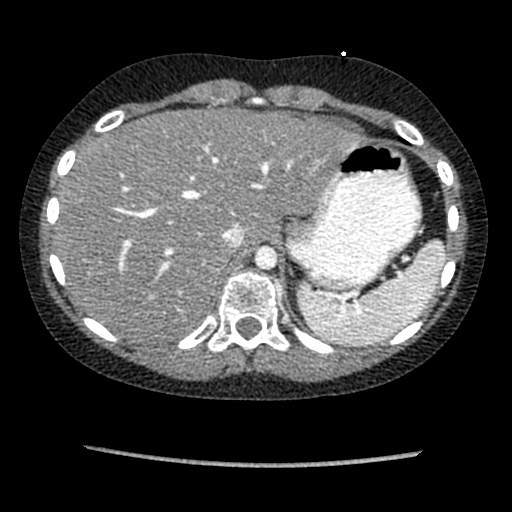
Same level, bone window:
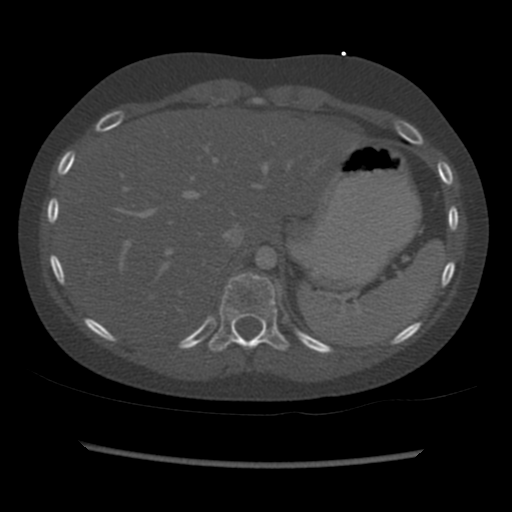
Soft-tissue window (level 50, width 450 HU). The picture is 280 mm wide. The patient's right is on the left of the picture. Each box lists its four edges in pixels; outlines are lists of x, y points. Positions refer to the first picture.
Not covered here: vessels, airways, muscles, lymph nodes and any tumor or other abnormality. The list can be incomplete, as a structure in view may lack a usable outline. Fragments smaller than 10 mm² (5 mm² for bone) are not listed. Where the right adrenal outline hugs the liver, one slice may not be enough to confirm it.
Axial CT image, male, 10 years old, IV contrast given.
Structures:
Liver at outline (196, 109) (239, 109) (280, 114) (358, 143) (337, 158) (317, 203) (310, 211) (285, 215) (275, 234) (250, 243) (228, 261) (207, 312) (194, 328) (167, 342) (124, 337) (88, 315) (70, 290) (55, 241) (63, 185) (83, 150) (104, 134) (154, 114). Vertebral canal: left=237, top=318, right=260, bottom=337. Stomach at outline (366, 144) (393, 148) (406, 160) (421, 205) (419, 228) (408, 245) (370, 282) (352, 289) (323, 287) (309, 278) (290, 257) (284, 242) (284, 227) (289, 220) (305, 220) (313, 214) (340, 158) (350, 149). Left adrenal at left=287, top=263, right=295, bottom=276. Spleen at outline (433, 238) (439, 239) (445, 250) (435, 286) (419, 313) (392, 336) (373, 345) (341, 346) (326, 343) (308, 325) (297, 301) (296, 287) (300, 280) (305, 280) (322, 296) (353, 300) (403, 272) (422, 246). Bone at left=46, top=198, right=59, bottom=223; left=49, top=255, right=64, bottom=284; left=57, top=151, right=75, bottom=175; left=84, top=318, right=116, bottom=341; left=95, top=110, right=123, bottom=131; outline (249, 272) (257, 275) (275, 290) (274, 306) (277, 309) (275, 322) (278, 331) (289, 345) (280, 350) (265, 342) (250, 348) (232, 342) (220, 351) (213, 351) (208, 347) (211, 339) (207, 338) (201, 344) (181, 348) (180, 342) (198, 328) (209, 315) (213, 316) (217, 323) (213, 332) (215, 334) (218, 331) (221, 319) (219, 302) (228, 279) with a hole (247, 315) (257, 318) (262, 326) (258, 334) (249, 340) (245, 340) (235, 329) (235, 323); left=281, top=314, right=292, bottom=325; outline (297, 331) (306, 333) (313, 338) (327, 344) (332, 350) (327, 353) (320, 353) (310, 349) (299, 339) (296, 334); left=390, top=322, right=421, bottom=344; outline (397, 121) (406, 122) (415, 128) (421, 136) (423, 141) (422, 143) (412, 143) (401, 136) (398, 133) (395, 126) (395, 122); left=437, top=161, right=453, bottom=185; left=441, top=261, right=454, bottom=287; left=448, top=206, right=458, bottom=230. Body surface (skin) at outline (178, 53) (258, 59) (352, 56) (399, 74) (434, 104) (463, 144) (477, 172) (487, 213) (487, 246) (480, 280) (469, 309) (454, 333) (430, 358) (392, 381) (342, 395) (279, 401) (202, 399) (150, 391) (105, 377) (70, 356) (52, 337) (34, 306) (20, 257) (20, 208) (34, 161) (59, 122) (102, 80) (135, 62).